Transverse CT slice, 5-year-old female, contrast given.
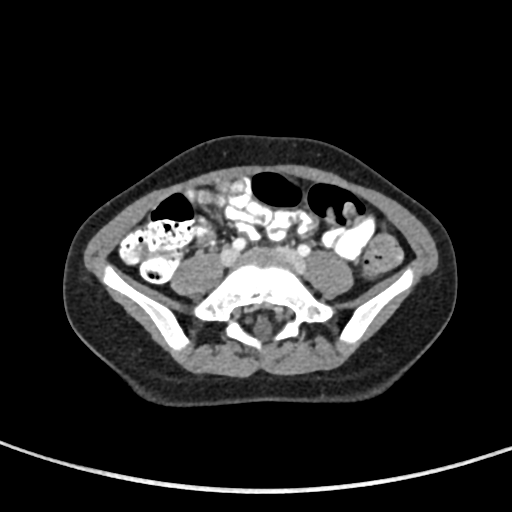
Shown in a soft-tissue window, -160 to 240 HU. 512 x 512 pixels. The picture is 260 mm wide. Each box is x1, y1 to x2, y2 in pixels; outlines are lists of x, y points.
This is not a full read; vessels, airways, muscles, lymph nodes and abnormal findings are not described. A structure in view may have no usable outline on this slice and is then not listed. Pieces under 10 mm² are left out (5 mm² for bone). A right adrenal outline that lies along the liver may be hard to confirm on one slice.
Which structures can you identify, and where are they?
| Organ or tissue | Where |
|---|---|
| Large intestine | outline [177, 190, 187, 196, 195, 209, 191, 238, 171, 277, 162, 283, 153, 283, 140, 274, 136, 265, 126, 265, 120, 259, 118, 245, 126, 234, 146, 221, 151, 209, 158, 202]; outline [260, 170, 286, 172, 301, 177, 308, 184, 321, 181, 344, 186, 366, 201, 367, 212, 359, 223, 341, 227, 316, 217, 304, 204, 289, 209, 269, 206, 254, 197, 250, 191, 250, 178]; outline [380, 219, 386, 221, 389, 231, 403, 252, 403, 256, 401, 262, 384, 275, 369, 278, 362, 272, 362, 259, 368, 243, 379, 231]; 25.8 cm² |
| Small intestine | outline [239, 178, 247, 179, 249, 193, 263, 205, 278, 211, 305, 211, 317, 221, 315, 227, 304, 234, 297, 233, 292, 228, 281, 241, 278, 241, 270, 239, 265, 228, 258, 225, 260, 239, 256, 242, 251, 241, 224, 216, 222, 208, 212, 204, 198, 203, 186, 193, 187, 190, 198, 189, 211, 191, 220, 182]; x1=194 y1=215 x2=213 y2=237; outline [370, 214, 372, 214, 374, 217, 374, 230, 359, 255, 355, 259, 348, 260, 340, 257, 329, 247, 325, 246, 322, 243, 321, 237, 325, 232, 333, 229, 354, 228, 363, 222]; 13.7 cm² |
| Bones | outline [107, 267, 110, 267, 122, 280, 136, 291, 167, 308, 175, 318, 188, 342, 179, 349, 173, 348, 166, 341, 150, 315, 137, 302, 127, 295, 112, 288, 104, 281, 105, 270]; outline [248, 265, 261, 269, 275, 267, 287, 270, 317, 302, 330, 308, 331, 315, 323, 321, 304, 320, 298, 324, 295, 335, 280, 339, 276, 337, 287, 324, 296, 319, 296, 313, 287, 305, 265, 300, 239, 305, 229, 313, 226, 320, 202, 319, 196, 315, 196, 308, 230, 274]; x1=227 y1=322 x2=259 y2=347; outline [407, 270, 410, 270, 412, 274, 412, 280, 409, 286, 392, 297, 378, 311, 359, 338, 353, 342, 341, 339, 341, 334, 355, 311, 360, 306, 388, 288] |
| Skin surface | outline [230, 135, 302, 137, 336, 146, 412, 197, 443, 226, 451, 241, 456, 264, 457, 288, 453, 310, 430, 348, 385, 391, 365, 399, 339, 403, 165, 405, 129, 388, 72, 328, 64, 306, 64, 268, 68, 250, 81, 225, 104, 203, 168, 160, 202, 142] |